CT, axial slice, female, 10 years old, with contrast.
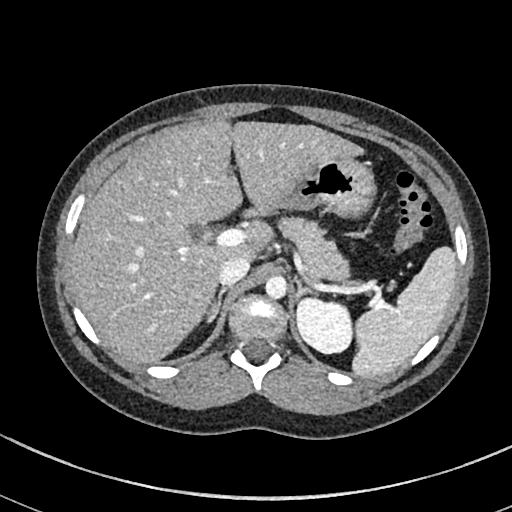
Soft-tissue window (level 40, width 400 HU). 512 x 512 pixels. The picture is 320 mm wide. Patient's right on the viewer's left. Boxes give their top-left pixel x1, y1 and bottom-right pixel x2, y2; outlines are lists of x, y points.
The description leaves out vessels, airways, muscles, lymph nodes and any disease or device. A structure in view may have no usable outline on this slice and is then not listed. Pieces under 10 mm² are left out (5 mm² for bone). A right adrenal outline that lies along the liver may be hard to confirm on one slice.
Anatomy:
Liver: outline [206, 121, 313, 125, 352, 142, 364, 151, 355, 155, 344, 153, 322, 161, 276, 203, 257, 207, 248, 197, 232, 146, 231, 166, 241, 192, 240, 205, 229, 215, 212, 221, 186, 220, 182, 224, 185, 237, 192, 246, 202, 248, 211, 244, 225, 228, 263, 220, 274, 228, 277, 238, 257, 248, 257, 256, 242, 278, 232, 285, 215, 288, 200, 321, 167, 355, 153, 363, 132, 361, 115, 352, 102, 339, 75, 300, 69, 262, 76, 231, 84, 210, 98, 189, 142, 147, 172, 130]
Gallbladder: outline [190, 221, 202, 222, 207, 228, 210, 238, 205, 245, 195, 245, 189, 239, 184, 226, 187, 222]
Right adrenal: outline [222, 287, 224, 287, 226, 290, 221, 294, 219, 310, 215, 318, 211, 322, 205, 323, 207, 311]
Duodenum: x1=242 y1=207 x2=257 y2=219
Vertebral canal: outline [252, 335, 266, 336, 271, 343, 271, 352, 269, 356, 263, 361, 252, 361, 248, 359, 244, 354, 244, 343, 247, 338]
Pancreas: outline [283, 216, 306, 218, 319, 224, 327, 231, 349, 264, 350, 276, 346, 284, 320, 282, 309, 278, 298, 247, 280, 231, 277, 221]
Stomach: outline [341, 156, 353, 157, 371, 168, 376, 185, 376, 196, 372, 207, 362, 218, 347, 220, 322, 207, 299, 211, 282, 207, 284, 200, 317, 167]
Left adrenal: outline [294, 274, 299, 276, 304, 286, 312, 289, 318, 295, 317, 296, 305, 293, 295, 303, 294, 298, 297, 291, 297, 283, 292, 278]
Left kidney: outline [305, 297, 336, 301, 347, 308, 352, 324, 352, 339, 346, 349, 337, 353, 322, 353, 303, 339, 297, 328, 296, 312, 300, 300]
Spleen: outline [443, 246, 451, 248, 455, 254, 456, 277, 448, 303, 430, 337, 412, 356, 393, 369, 374, 375, 354, 373, 350, 366, 356, 339, 356, 319, 368, 310, 392, 308, 397, 296, 421, 269, 426, 258]
Large bowel: outline [401, 169, 411, 171, 427, 193, 435, 222, 424, 231, 425, 237, 421, 241, 411, 249, 396, 256, 390, 253, 389, 248, 398, 226, 399, 190, 396, 185, 395, 176]
Bone: outline [80, 196, 83, 197, 83, 204, 73, 229, 70, 232, 67, 232, 66, 220, 68, 217, 68, 213, 70, 211, 72, 204]; outline [76, 308, 82, 313, 91, 326, 98, 340, 97, 342, 91, 340, 79, 326, 74, 313, 74, 310]; outline [154, 366, 171, 367, 175, 368, 178, 371, 171, 377, 158, 378, 148, 372, 148, 369]; outline [236, 350, 238, 350, 242, 354, 249, 364, 256, 367, 266, 363, 275, 353, 280, 357, 279, 363, 264, 374, 261, 379, 259, 389, 255, 387, 249, 372, 235, 364, 231, 360, 231, 356]; outline [260, 300, 266, 304, 269, 304, 273, 308, 274, 315, 252, 315, 247, 311, 249, 310, 249, 307, 252, 302]; x1=328 y1=372 x2=351 y2=385; outline [434, 336, 437, 336, 438, 339, 431, 351, 416, 363, 412, 363, 412, 360, 420, 349]; outline [458, 227, 463, 232, 466, 241, 466, 256, 463, 262, 458, 257, 456, 249, 455, 232]
Body surface (skin): outline [227, 84, 305, 86, 349, 94, 386, 106, 431, 136, 459, 166, 473, 187, 483, 211, 489, 241, 490, 284, 485, 318, 477, 340, 458, 372, 430, 401, 406, 417, 371, 431, 333, 439, 304, 439, 260, 429, 215, 435, 179, 433, 128, 417, 101, 401, 70, 372, 55, 350, 40, 311, 36, 257, 42, 221, 60, 178, 89, 142, 132, 110, 170, 94]